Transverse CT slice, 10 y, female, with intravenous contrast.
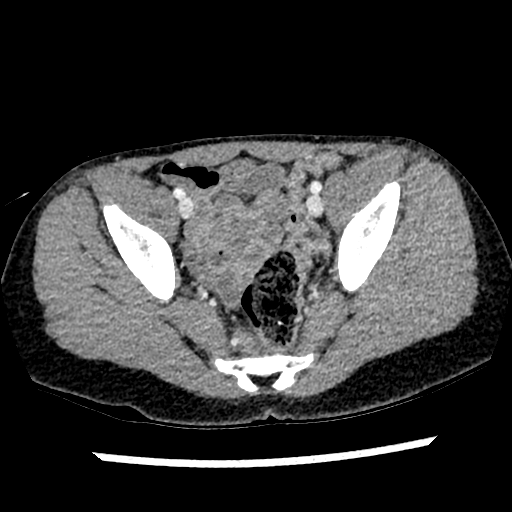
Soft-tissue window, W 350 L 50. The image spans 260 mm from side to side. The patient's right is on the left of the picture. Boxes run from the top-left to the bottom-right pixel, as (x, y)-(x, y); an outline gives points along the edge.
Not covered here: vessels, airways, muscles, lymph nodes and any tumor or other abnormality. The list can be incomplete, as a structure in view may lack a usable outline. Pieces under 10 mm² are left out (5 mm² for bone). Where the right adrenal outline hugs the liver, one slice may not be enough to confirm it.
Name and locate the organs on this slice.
| Organ or tissue | Where |
|---|---|
| Small intestine | outline (244, 157) (260, 163) (274, 161) (284, 168) (283, 191) (288, 213) (280, 223) (283, 232) (281, 242) (263, 258) (249, 280) (238, 290) (236, 309) (231, 310) (225, 308) (215, 293) (199, 282) (186, 266) (182, 256) (184, 228) (194, 216) (196, 207) (185, 190) (160, 177) (159, 169) (167, 160) (181, 166) (218, 167) with a hole (243, 188) (257, 196) (248, 206) (229, 193) (219, 196) (213, 204) (210, 201) (211, 196) (221, 189) (236, 191) |
| Rectum | outline (284, 245) (291, 247) (299, 256) (303, 274) (295, 342) (289, 350) (282, 352) (244, 351) (238, 346) (235, 336) (239, 324) (239, 294) (262, 263) |
| Large intestine | outline (318, 151) (338, 153) (343, 164) (322, 176) (309, 175) (304, 182) (308, 191) (304, 201) (305, 210) (329, 233) (331, 246) (330, 257) (321, 253) (312, 256) (313, 265) (305, 284) (305, 267) (302, 257) (292, 245) (284, 243) (286, 232) (283, 224) (290, 213) (286, 181) (292, 166) (299, 158) |
| Bones | outline (113, 204) (139, 224) (156, 232) (169, 246) (174, 265) (175, 283) (171, 296) (166, 300) (153, 295) (134, 275) (121, 256) (109, 232) (103, 212) (104, 206); outline (308, 354) (312, 354) (313, 356) (309, 365) (298, 370) (293, 376) (293, 383) (281, 390) (273, 386) (280, 377) (281, 371) (266, 374) (247, 373) (246, 376) (256, 387) (254, 391) (248, 391) (238, 385) (238, 379) (233, 374) (220, 371) (215, 364) (217, 359) (233, 361) (244, 358) (258, 358) (275, 355) (302, 357); outline (392, 182) (396, 182) (399, 186) (399, 199) (390, 238) (364, 282) (354, 290) (348, 290) (339, 278) (337, 268) (341, 237) (353, 215) (363, 209) (386, 184) |
| Skin surface | outline (254, 134) (397, 136) (424, 144) (448, 160) (477, 192) (510, 247) (510, 300) (486, 360) (475, 369) (407, 401) (371, 413) (308, 423) (266, 420) (224, 429) (161, 425) (131, 410) (87, 401) (39, 383) (22, 358) (1, 300) (1, 266) (24, 218) (40, 196) (67, 171) (99, 156) (201, 138) |